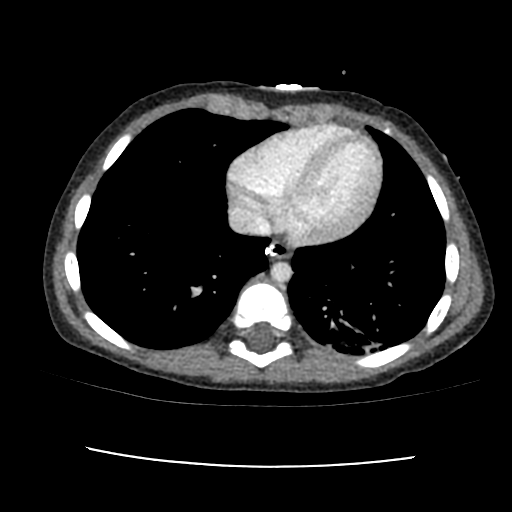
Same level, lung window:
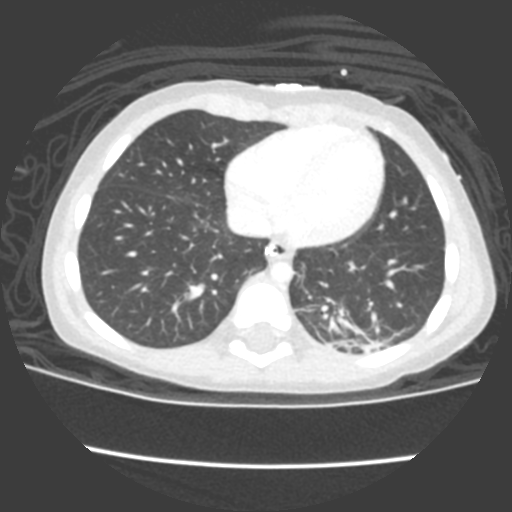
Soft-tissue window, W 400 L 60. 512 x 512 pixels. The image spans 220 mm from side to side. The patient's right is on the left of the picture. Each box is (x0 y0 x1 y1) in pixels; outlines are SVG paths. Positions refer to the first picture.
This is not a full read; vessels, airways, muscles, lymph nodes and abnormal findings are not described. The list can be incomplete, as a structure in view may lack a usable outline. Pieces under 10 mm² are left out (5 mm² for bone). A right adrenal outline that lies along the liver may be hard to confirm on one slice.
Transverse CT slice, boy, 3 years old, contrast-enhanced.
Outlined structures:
Spinal canal: (249 329 274 351)
Right lung: outline M189 108L246 122L270 120L285 126L238 153L225 170L223 187L227 227L242 236L267 238L268 243L263 249L267 266L244 281L227 316L204 339L180 347L157 349L127 339L92 310L80 280L78 237L98 183L130 143L157 120Z with a hole M200 283L204 290L191 299L189 287Z
Left lung: outline M370 130H377L394 140L415 163L427 183L445 231L443 289L423 326L404 341L387 345L384 341L367 337L343 317L344 309L340 308L337 321L366 341L358 343L352 339H340L321 343L304 328L290 304L288 285L295 273L292 259L299 248L323 246L347 238L371 216L382 191L384 158Z
Heart: outline M317 122L351 124L372 137L382 162L380 187L371 213L354 230L333 241L291 248L279 239L243 226L237 220L226 192L227 172L238 156L274 134Z
Esophagus: (265 241 292 261)
Bones: (64 252 79 290); (74 195 90 227); outline M88 312L95 315L120 336L127 344L128 348L120 347L101 336L88 323L85 317L86 313Z; (103 136 129 169); outline M233 341H240L243 343L248 351L260 355L273 351L279 344L283 342L289 345L291 352L262 367H259L250 361L232 353L230 344Z; outline M258 283H265L274 287L283 297L287 311L285 314L290 320L287 329L283 330L277 328L265 320L255 321L247 327H239L235 323V317L238 312V303L242 294L249 287Z; outline M403 344H406L408 346L406 351L395 359L382 365L376 367H366L360 365L357 362L369 355Z; (428 176 448 219); (428 295 450 332); (445 244 459 281)
Skin surface: outline M209 81L303 85L355 92L391 106L414 120L449 163L471 206L483 239L493 279V302L477 333L438 362L385 385L328 394L225 392L189 387L135 371L67 341L50 316L43 284V261L52 217L76 166L98 135L135 102L172 86Z